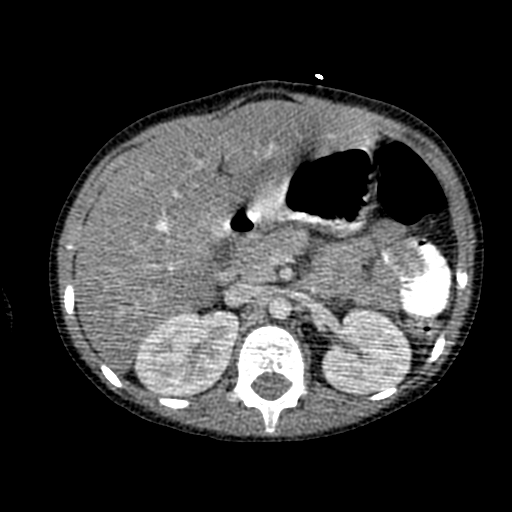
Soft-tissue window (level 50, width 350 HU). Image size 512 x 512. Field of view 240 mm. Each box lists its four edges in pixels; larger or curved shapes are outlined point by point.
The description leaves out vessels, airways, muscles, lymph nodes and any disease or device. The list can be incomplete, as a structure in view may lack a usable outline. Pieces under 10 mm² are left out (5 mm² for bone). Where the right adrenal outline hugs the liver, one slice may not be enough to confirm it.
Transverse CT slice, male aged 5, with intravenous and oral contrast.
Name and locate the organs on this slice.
| Organ or tissue | Where |
|---|---|
| Vertebral canal | left=253, top=373, right=287, bottom=400 |
| Liver | outline (264, 99) (307, 102) (357, 114) (373, 125) (376, 135) (367, 144) (298, 156) (250, 203) (237, 206) (229, 216) (227, 228) (215, 247) (211, 261) (211, 278) (221, 299) (220, 306) (210, 311) (181, 311) (167, 318) (143, 341) (134, 366) (125, 372) (115, 370) (86, 336) (76, 300) (78, 243) (98, 191) (126, 155) (159, 134) |
| Gallbladder | left=216, top=241, right=231, bottom=259 |
| Stomach | outline (347, 147) (365, 149) (372, 163) (370, 218) (361, 231) (336, 237) (298, 220) (274, 225) (258, 220) (254, 213) (256, 202) (298, 159) |
| Pancreas | outline (286, 223) (299, 224) (308, 231) (309, 236) (304, 251) (281, 262) (276, 267) (271, 280) (266, 282) (250, 281) (241, 270) (242, 256) (248, 244) (262, 231) |
| Duodenum | outline (236, 208) (245, 209) (253, 220) (254, 226) (251, 231) (249, 240) (240, 253) (239, 276) (228, 289) (223, 290) (217, 285) (216, 276) (228, 264) (233, 254) (233, 246) (230, 239) (229, 221) (233, 211) |
| Small bowel | outline (377, 224) (400, 226) (420, 234) (442, 253) (451, 278) (447, 303) (440, 313) (424, 316) (359, 307) (320, 297) (304, 287) (302, 272) (318, 248) (361, 236) |
| Large bowel | outline (383, 138) (395, 138) (411, 147) (439, 180) (452, 213) (457, 241) (458, 260) (454, 267) (436, 244) (390, 221) (381, 213) (372, 149) (374, 142); left=406, top=316, right=441, bottom=348 |
| Right kidney | outline (221, 311) (231, 312) (237, 317) (238, 329) (227, 364) (210, 387) (194, 395) (177, 396) (149, 389) (142, 382) (136, 371) (140, 353) (158, 327) (179, 314) (206, 316) |
| Left kidney | outline (357, 308) (375, 310) (389, 318) (405, 336) (411, 351) (409, 367) (399, 381) (367, 394) (341, 391) (328, 383) (322, 372) (325, 354) (341, 338) (342, 317) |
| Bone | left=64, top=286, right=74, bottom=313; left=102, top=365, right=121, bottom=386; left=160, top=398, right=188, bottom=408; outline (265, 326) (275, 326) (286, 331) (297, 344) (303, 363) (304, 393) (297, 398) (294, 406) (284, 407) (279, 412) (278, 422) (272, 429) (264, 426) (261, 411) (256, 407) (247, 406) (234, 390) (238, 383) (240, 351) (246, 338) (254, 330) with a hole (262, 372) (269, 375) (274, 372) (282, 373) (292, 382) (292, 386) (276, 400) (265, 400) (250, 387) (251, 382); left=371, top=387, right=395, bottom=399; left=430, top=338, right=444, bottom=360; left=457, top=272, right=467, bottom=287 |
| Body surface (skin) | outline (264, 80) (305, 82) (354, 92) (397, 106) (428, 125) (450, 149) (473, 192) (483, 233) (483, 274) (475, 316) (461, 349) (440, 380) (418, 399) (375, 421) (326, 437) (275, 442) (225, 441) (179, 431) (139, 417) (108, 398) (86, 377) (68, 353) (56, 326) (49, 291) (49, 253) (54, 227) (70, 190) (92, 157) (115, 134) (136, 120) (168, 106) |